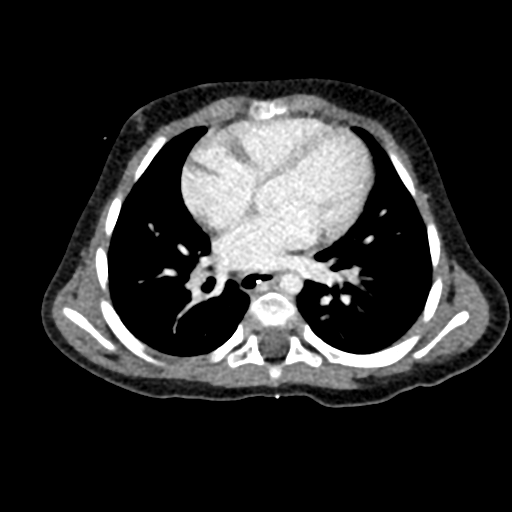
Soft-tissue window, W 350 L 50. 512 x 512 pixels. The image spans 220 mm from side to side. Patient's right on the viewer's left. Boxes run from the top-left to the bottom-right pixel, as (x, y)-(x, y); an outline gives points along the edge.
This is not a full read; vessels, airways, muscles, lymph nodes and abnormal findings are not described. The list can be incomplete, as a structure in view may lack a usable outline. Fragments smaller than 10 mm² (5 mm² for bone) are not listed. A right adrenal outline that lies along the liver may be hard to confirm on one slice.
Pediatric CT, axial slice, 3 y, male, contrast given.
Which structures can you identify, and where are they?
[{"structure": "right lung", "location": ["outline (194, 128) (203, 132) (181, 165) (179, 194) (192, 221) (206, 236) (209, 250) (203, 253) (200, 249) (191, 250) (180, 241) (175, 244) (192, 267) (182, 285) (189, 293) (189, 300) (175, 315) (171, 330) (176, 332) (178, 321) (191, 308) (218, 298) (230, 281) (247, 297) (247, 306) (233, 332) (221, 344) (201, 353) (180, 355) (149, 344) (122, 320) (112, 298) (108, 258) (120, 212) (133, 188) (169, 142) with a hole (165, 266) (174, 267) (179, 275) (157, 278)"], "area": "28.9 cm²"},
{"structure": "heart", "location": ["outline (290, 118) (313, 118) (338, 124) (362, 141) (369, 153) (371, 167) (365, 200) (353, 222) (331, 241) (293, 249) (257, 267) (230, 269) (214, 252) (213, 232) (191, 213) (184, 202) (181, 189) (184, 163) (197, 142) (213, 130) (242, 120)"], "area": "40.7 cm²"},
{"structure": "esophagus", "location": ["(239, 271)-(277, 291)"]},
{"structure": "spinal canal", "location": ["outline (271, 327) (283, 330) (286, 332) (288, 336) (288, 348) (286, 353) (281, 357) (267, 357) (262, 354) (259, 348) (260, 339) (264, 332)"]},
{"structure": "left lung", "location": ["outline (358, 129) (368, 132) (381, 144) (414, 199) (425, 224) (433, 270) (425, 305) (409, 331) (390, 346) (364, 354) (342, 351) (324, 342) (303, 320) (296, 306) (296, 296) (305, 281) (324, 288) (338, 276) (336, 261) (317, 252) (350, 225) (368, 190) (370, 160) (356, 134)"], "area": "30.3 cm²"},
{"structure": "bones", "location": ["outline (65, 308) (73, 310) (85, 318) (92, 327) (113, 346) (113, 348) (110, 349) (104, 346) (87, 330) (70, 319) (64, 313)", "(96, 248)-(107, 287)", "outline (103, 301) (110, 305) (124, 327) (142, 346) (142, 352) (152, 361) (149, 361) (133, 352) (115, 334) (106, 321) (102, 312) (101, 304)", "(105, 198)-(120, 233)", "outline (159, 138) (164, 139) (163, 143) (143, 171) (138, 177) (136, 177) (136, 171) (142, 160)", "outline (240, 325) (242, 327) (242, 339) (220, 359) (215, 361) (213, 359) (214, 352) (234, 334)", "outline (252, 335) (256, 338) (257, 350) (262, 358) (263, 363) (257, 364) (247, 362) (232, 367) (228, 363) (228, 357) (231, 354) (240, 350) (247, 343) (249, 337)", "outline (261, 292) (286, 294) (290, 298) (290, 301) (294, 308) (294, 312) (282, 324) (279, 323) (274, 325) (265, 325) (251, 309) (252, 299)", "(259, 104)-(285, 118)", "(286, 337)-(321, 366)", "outline (305, 326) (308, 326) (318, 338) (332, 348) (355, 355) (374, 354) (396, 346) (415, 336) (417, 339) (404, 355) (390, 364) (376, 367) (359, 367) (330, 361) (316, 347) (306, 340) (304, 337)", "outline (392, 155) (395, 156) (408, 174) (413, 185) (413, 193) (406, 186) (396, 169) (391, 157)", "outline (462, 311) (465, 311) (468, 314) (468, 318) (463, 323) (457, 325) (444, 334) (425, 354) (420, 357) (414, 356) (416, 352) (429, 344) (448, 323)", "(424, 279)-(441, 320)", "(428, 225)-(439, 265)"]},
{"structure": "skin surface", "location": ["outline (301, 77) (342, 80) (376, 90) (398, 102) (415, 120) (429, 144) (472, 249) (510, 296) (510, 330) (496, 347) (480, 362) (445, 381) (378, 403) (351, 407) (329, 406) (299, 397) (235, 400) (152, 397) (112, 384) (67, 357) (52, 342) (44, 327) (44, 295) (110, 149) (127, 120) (149, 102) (199, 84)"]}]